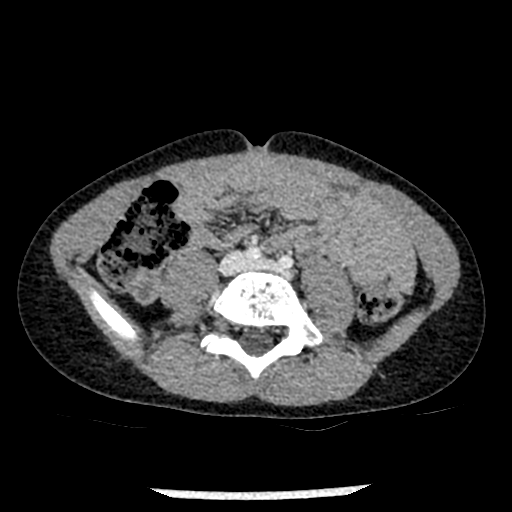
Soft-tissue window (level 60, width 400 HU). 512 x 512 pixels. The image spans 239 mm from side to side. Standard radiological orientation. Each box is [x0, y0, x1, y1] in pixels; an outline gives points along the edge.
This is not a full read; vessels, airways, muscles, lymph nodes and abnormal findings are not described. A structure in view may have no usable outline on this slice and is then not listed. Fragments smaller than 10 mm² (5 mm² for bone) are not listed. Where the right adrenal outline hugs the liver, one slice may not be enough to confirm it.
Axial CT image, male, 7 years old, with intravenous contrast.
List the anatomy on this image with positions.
Large bowel: outline 155,180 168,180 176,187 178,192 172,211 191,228 189,242 162,268 141,274 127,292 115,291 107,285 98,270 100,248 130,202; outline 378,283 387,284 399,292 403,299 402,308 397,315 390,319 378,323 365,323 359,318 357,297 362,289 369,285
Small bowel: outline 156,272 162,278 161,288 157,298 152,303 146,305 137,302 132,297 132,289 135,283 142,276; outline 248,162 306,170 353,185 375,198 399,223 413,246 416,272 411,292 407,294 386,281 358,284 334,258 322,253 301,258 289,246 275,256 265,254 261,244 269,237 296,225 312,226 317,221 315,218 290,220 275,209 218,209 205,222 218,240 242,224 252,223 259,228 243,236 233,249 226,251 192,246 193,226 175,213 179,190 173,179
Bone: outline 94,291 131,326 135,333 135,336 133,338 126,338 121,336 116,331 113,330 101,316 90,297; outline 245,271 272,274 287,281 322,336 319,343 304,344 294,355 281,355 257,377 253,377 242,363 231,356 207,351 207,347 200,344 210,334 227,337 237,342 248,355 259,357 288,336 287,325 238,323 214,309 222,292
Body surface (skin): outline 209,130 230,130 253,140 263,140 283,132 319,136 395,172 438,203 466,237 483,287 483,331 475,354 464,370 437,393 404,407 320,419 274,419 201,415 121,401 82,387 53,368 31,342 18,307 20,269 36,232 58,205 100,176 160,146